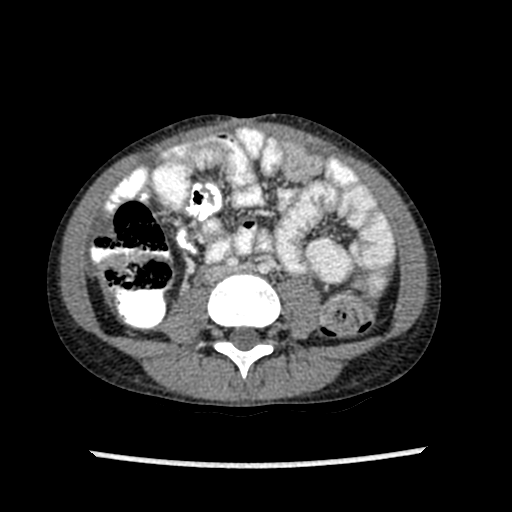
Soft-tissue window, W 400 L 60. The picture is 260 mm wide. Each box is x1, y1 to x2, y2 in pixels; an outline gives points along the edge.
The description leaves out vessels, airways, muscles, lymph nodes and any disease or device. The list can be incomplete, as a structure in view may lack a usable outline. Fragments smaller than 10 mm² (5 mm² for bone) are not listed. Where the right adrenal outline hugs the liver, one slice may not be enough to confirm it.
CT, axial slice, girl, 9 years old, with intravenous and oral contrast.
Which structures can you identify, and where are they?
| Structure | Location |
|---|---|
| Small intestine | outline [239, 125, 256, 126, 330, 152, 347, 163, 366, 184, 387, 215, 396, 250, 391, 281, 376, 307, 366, 295, 369, 284, 363, 270, 354, 271, 343, 283, 331, 284, 282, 270, 278, 257, 269, 252, 247, 257, 230, 253, 222, 262, 209, 265, 175, 244, 174, 223, 159, 201, 131, 196, 119, 202, 111, 213, 104, 212, 102, 206, 110, 192, 125, 175, 148, 158, 193, 138] with a hole [332, 211, 358, 230, 351, 246, 346, 249, 331, 238, 319, 237, 304, 247, 305, 237] |
| Large intestine | outline [133, 198, 143, 198, 155, 212, 173, 261, 173, 282, 163, 294, 165, 317, 152, 329, 137, 329, 123, 320, 102, 282, 91, 250, 93, 237, 101, 233, 115, 234, 112, 216, 120, 204]; x1=318 y1=278 x2=376 y2=338 |
| Skeleton | outline [234, 275, 252, 275, 265, 281, 271, 287, 277, 296, 280, 307, 277, 317, 272, 322, 261, 327, 222, 325, 210, 316, 208, 302, 213, 290, 220, 282]; outline [218, 342, 229, 342, 240, 351, 248, 351, 259, 344, 270, 345, 273, 349, 270, 353, 263, 355, 253, 361, 247, 369, 245, 377, 243, 377, 237, 364, 229, 356, 218, 351, 214, 347, 214, 345] |
| Outer skin contour | outline [207, 114, 290, 114, 317, 122, 368, 152, 409, 195, 433, 241, 441, 292, 431, 339, 416, 363, 399, 378, 368, 393, 330, 403, 258, 407, 193, 405, 141, 395, 112, 385, 87, 370, 67, 350, 50, 314, 47, 269, 52, 241, 68, 206, 90, 176, 129, 144, 174, 122] |